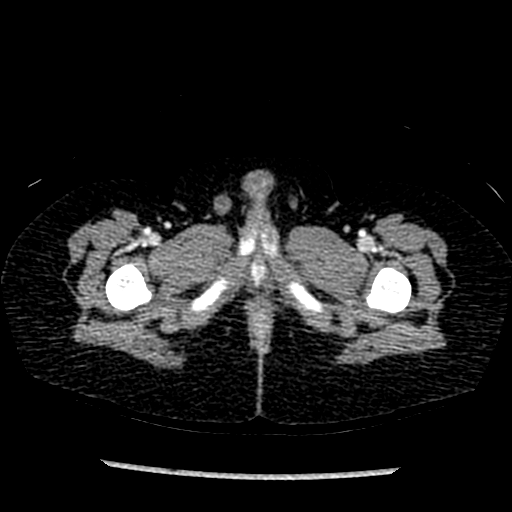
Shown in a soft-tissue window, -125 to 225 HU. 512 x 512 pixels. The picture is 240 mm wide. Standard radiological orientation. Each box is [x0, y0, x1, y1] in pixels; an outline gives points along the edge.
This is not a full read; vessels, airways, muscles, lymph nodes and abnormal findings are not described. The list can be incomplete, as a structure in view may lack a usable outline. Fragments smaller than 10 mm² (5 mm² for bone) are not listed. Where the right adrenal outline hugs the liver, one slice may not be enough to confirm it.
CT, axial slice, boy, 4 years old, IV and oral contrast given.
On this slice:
- Right proximal femur: [105, 263, 150, 311]
- Left proximal femur: [366, 266, 411, 312]
- Other bones: [193, 279, 225, 310]; [290, 283, 320, 311]
- Skin surface: outline 240,155 279,155 308,160 319,166 346,194 378,181 424,186 450,197 482,222 510,252 510,301 487,363 473,386 455,397 380,417 294,427 265,421 218,425 164,419 72,393 37,378 22,358 1,301 1,258 30,221 60,196 85,184 133,179 167,190 187,170 200,163